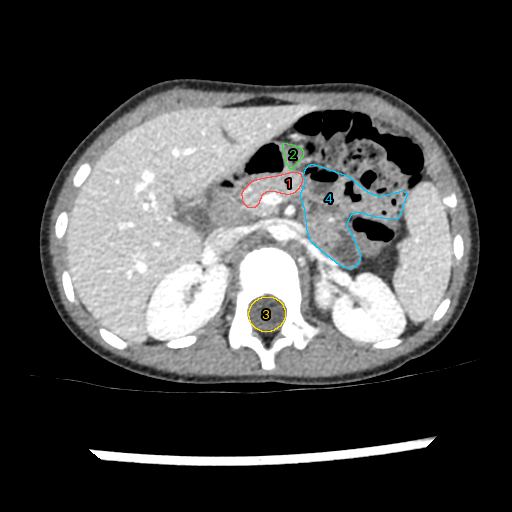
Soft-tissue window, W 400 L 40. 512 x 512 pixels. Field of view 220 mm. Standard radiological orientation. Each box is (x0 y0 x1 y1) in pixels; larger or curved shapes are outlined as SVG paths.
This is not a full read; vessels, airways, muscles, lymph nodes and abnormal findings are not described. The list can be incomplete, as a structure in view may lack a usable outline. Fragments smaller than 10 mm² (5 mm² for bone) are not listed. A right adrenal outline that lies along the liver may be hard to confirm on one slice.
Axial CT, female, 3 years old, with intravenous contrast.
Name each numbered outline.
1: pancreas
2: stomach
3: spinal canal
4: small intestine
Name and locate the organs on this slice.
| Structure | Location |
|---|---|
| Liver | outline M290 104L315 107L258 143L231 170L195 195L177 194L173 197L174 218L201 236L200 256L196 261L170 270L152 288L144 310L145 339L130 341L97 320L81 301L72 282L66 242L76 198L104 152L131 129L169 112Z |
| Right kidney | outline M187 264H194L202 269L219 264L227 268L221 303L207 321L192 331L169 339L156 338L149 333L146 326L151 296L169 273Z |
| Gallbladder | (178 199 212 232) |
| Duodenum | outline M267 141H275L280 144L285 169L281 173L248 179L244 181L233 194L218 196L214 191L215 184L221 178L237 168L256 147Z |
| Pancreas | outline M289 172H298L302 176L301 185L295 192L285 194L275 191H267L261 196L259 203L255 207H247L243 203L241 193L251 181Z |
| Spinal canal | (248 297 285 331) |
| Stomach | (282 143 303 169) |
| Large intestine | outline M319 108L361 110L381 126L414 138L424 154L421 180L409 191L398 189L379 194L366 189L351 175L309 158L301 139L291 128L303 115Z; (350 214 400 257) |
| Small intestine | outline M310 164L344 174L378 196L399 191L407 193L398 218L375 217L359 212L350 216L347 226L360 253V260L354 267L339 265L309 239L300 192L304 184V170Z |
| Left kidney | outline M363 272L379 278L399 303L405 323L398 335L378 341H363L349 337L337 327L332 310L318 306L314 279L321 276L349 296L353 308L358 309L361 305L357 299L356 277Z |
| Spleen | outline M423 182H429L435 187L445 210L450 236V265L447 285L435 309L424 319L416 321L406 311L394 287L393 276L400 263L402 241L410 235L405 221L406 203L412 191Z |
| Bones | (55 212 68 237); (62 272 74 301); (73 164 90 186); (100 328 126 349); (167 335 195 348); outline M269 247L277 248L292 258L297 269L301 295L300 314L317 331L302 348L296 347L292 342L277 350L273 354L274 366L264 369L260 356L254 349L243 345L232 347L229 335L237 296L242 290L240 264L248 253Z with a hole M264 293H271L282 300L287 309L281 329L285 337L277 340L270 350L264 349L260 341L251 334V325L247 318L249 302Z; (374 337 400 348); (433 299 449 320); (443 194 456 207); (453 235 463 259) |
| Skin surface | outline M176 79L272 85L362 84L397 97L420 114L455 158L468 185L478 225L479 253L473 286L463 311L446 336L429 351L397 369L353 385L329 388L275 383L167 382L122 368L81 342L58 313L44 279L40 228L48 195L69 156L104 118L138 92Z |